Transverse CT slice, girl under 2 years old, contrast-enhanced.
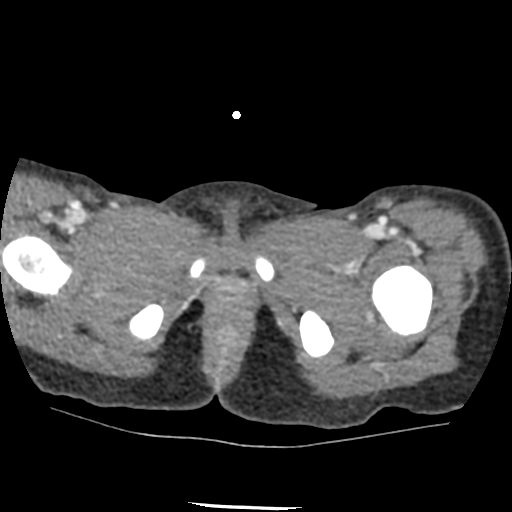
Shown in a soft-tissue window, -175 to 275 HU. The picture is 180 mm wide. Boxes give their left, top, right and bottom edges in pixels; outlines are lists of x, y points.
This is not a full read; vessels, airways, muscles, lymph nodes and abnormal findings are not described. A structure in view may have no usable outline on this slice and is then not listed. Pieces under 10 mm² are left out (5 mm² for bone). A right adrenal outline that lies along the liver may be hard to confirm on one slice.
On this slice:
[{"structure": "right proximal femur", "location": ["outline (27, 237) (34, 237) (46, 243) (59, 260) (70, 269) (68, 276) (53, 294) (39, 292) (22, 285) (10, 274) (4, 263) (4, 250) (6, 247) (12, 242)"]},
{"structure": "left proximal femur", "location": ["outline (400, 266) (411, 267) (423, 276) (431, 287) (431, 301) (425, 325) (421, 330) (408, 335) (401, 335) (388, 325) (377, 309) (372, 296) (375, 281) (388, 270)"]},
{"structure": "other bones", "location": ["left=129, top=304, right=163, bottom=339", "left=190, top=259, right=204, bottom=277", "left=255, top=257, right=273, bottom=281", "left=299, top=310, right=333, bottom=357"]},
{"structure": "skin surface", "location": ["outline (34, 163) (75, 172) (114, 190) (142, 197) (166, 196) (214, 181) (248, 182) (322, 205) (346, 204) (378, 189) (398, 184) (458, 188) (485, 201) (510, 227) (511, 272) (507, 298) (510, 309) (470, 392) (457, 406) (438, 414) (389, 411) (352, 427) (322, 429) (262, 423) (215, 407) (185, 410) (110, 408) (63, 397) (46, 390) (32, 376) (1, 310) (4, 304) (0, 282) (0, 229) (4, 208) (1, 200) (19, 170)"]}]